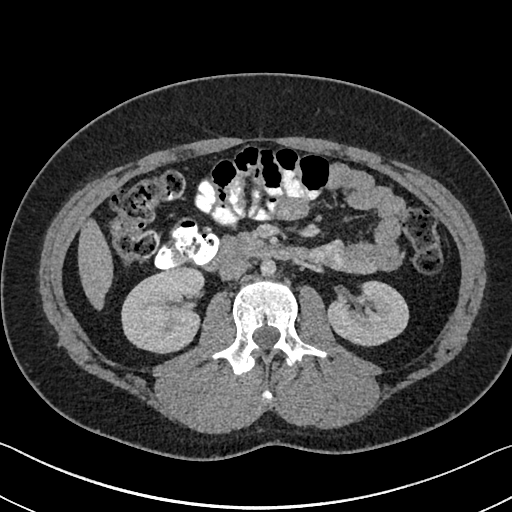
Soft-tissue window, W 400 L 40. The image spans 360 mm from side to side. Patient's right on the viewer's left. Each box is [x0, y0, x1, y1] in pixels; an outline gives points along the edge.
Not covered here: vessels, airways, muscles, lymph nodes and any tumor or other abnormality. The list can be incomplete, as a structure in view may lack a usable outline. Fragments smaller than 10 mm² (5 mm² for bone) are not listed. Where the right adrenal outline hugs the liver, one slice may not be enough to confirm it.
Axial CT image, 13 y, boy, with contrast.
Structures:
Liver: outline 89,217 93,217 98,222 107,241 113,263 113,278 101,311 95,310 89,303 82,287 77,267 78,237 82,224. Large intestine: outline 167,169 183,174 185,190 181,199 162,201 155,207 156,217 152,223 161,237 155,253 168,241 170,224 179,216 194,218 201,231 217,234 218,246 213,256 201,265 183,264 161,269 155,265 154,254 146,261 136,261 127,267 113,248 108,224 116,213 109,206 109,199 115,190 128,189 141,178 154,177; outline 410,207 426,207 432,210 436,215 437,230 441,239 444,257 443,268 436,276 431,277 425,275 411,263 415,250 401,227 406,210. Right kidney at outline 176,267 196,268 204,279 199,291 184,295 181,299 185,307 200,317 197,333 187,346 170,353 148,351 133,345 122,329 121,311 126,296 149,276. Small intestine: outline 246,146 290,148 317,154 363,170 377,184 390,187 405,201 397,237 400,267 392,272 358,275 312,261 313,248 335,239 346,244 357,240 375,241 372,231 380,218 378,212 374,208 360,210 351,207 346,190 330,192 325,189 309,213 296,220 256,221 246,217 227,227 199,211 194,198 200,180 210,173 217,160 228,158 with a hole 247,176 253,185 252,203 246,209 243,187 with a hole 264,190 268,193 266,208 259,203. Duodenum at outline 225,234 229,234 236,238 241,246 247,250 258,251 276,246 300,246 306,248 309,251 309,258 304,261 295,256 286,261 283,261 272,257 233,257 222,263 215,272 204,268 203,266 209,263 218,253 220,248 220,241. The pancreas is at outline 239,232 246,232 254,238 264,241 267,243 267,247 251,249 243,246 236,236. Spinal canal at outline 263,326 271,326 279,331 278,338 269,348 263,348 259,346 253,339 254,331. Left kidney at outline 364,280 379,281 390,285 402,296 409,309 404,329 394,338 376,346 359,345 343,338 333,329 327,314 328,307 334,300 345,301 356,314 361,316 365,314 365,308 374,311 376,309 374,302 355,287. The skeleton is at outline 257,282 280,284 290,291 297,305 297,314 293,322 295,332 302,343 325,352 323,357 304,353 301,359 288,364 288,355 282,349 274,347 280,338 280,331 266,323 257,327 251,335 257,347 249,353 254,364 247,371 237,374 227,358 213,357 235,341 237,329 233,316 234,301 243,288. Outer skin contour at outline 244,72 279,72 342,80 377,90 412,106 447,129 474,154 510,206 510,361 483,395 453,419 410,439 355,453 318,453 284,445 268,445 226,459 189,461 137,449 80,427 53,409 21,372 1,327 1,253 18,207 40,170 78,130 126,100 176,82.